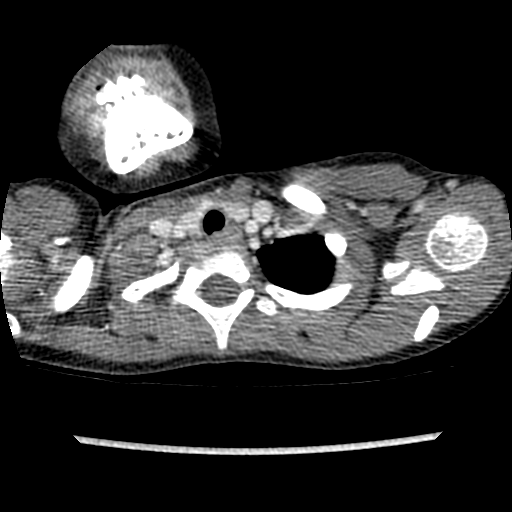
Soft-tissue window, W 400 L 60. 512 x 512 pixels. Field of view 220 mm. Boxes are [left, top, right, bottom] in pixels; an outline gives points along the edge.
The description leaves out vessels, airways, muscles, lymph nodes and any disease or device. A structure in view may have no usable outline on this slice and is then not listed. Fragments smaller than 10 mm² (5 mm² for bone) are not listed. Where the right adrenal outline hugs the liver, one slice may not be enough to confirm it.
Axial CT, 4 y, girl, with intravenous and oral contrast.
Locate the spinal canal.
Outline 217,274 228,276 235,284 235,299 229,305 217,307 211,306 208,305 201,296 201,288 205,280.
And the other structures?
- Esophagus: [218, 225, 242, 243]
- Left lung: outline 300,235 318,236 323,241 333,262 327,283 321,289 313,292 296,291 272,281 264,271 258,255 261,249 277,240
- Bones: [0, 234, 15, 279]; [9, 314, 19, 334]; outline 82,256 88,256 92,260 93,269 89,285 81,297 72,306 66,310 56,310 53,306 54,297 58,293 67,277 70,275 71,269; outline 135,74 147,82 147,86 142,87 150,96 174,108 191,123 192,133 185,142 154,154 123,174 114,171 107,161 104,138 108,132 109,118 105,105 97,103 95,97 108,80 115,83 120,75 131,78; outline 172,266 178,268 178,274 173,281 163,284 145,293 135,303 128,301 122,297 123,291 133,282 145,279 156,273 164,272; outline 224,252 238,254 249,272 249,277 240,283 220,272 214,272 195,289 196,294 213,307 233,304 240,293 247,289 253,290 253,295 231,324 225,347 220,348 215,332 207,320 197,310 188,305 180,302 175,303 173,297 184,280 188,268 194,266 201,269 206,259; [257, 298, 276, 315]; outline 269,284 301,295 313,295 334,287 338,284 350,284 351,287 344,297 336,304 322,310 311,310 298,307 291,308 282,305 266,291 265,288; outline 293,184 300,185 312,191 321,200 325,210 322,213 315,215 300,209 294,205 283,193 285,188; [325, 233, 346, 256]; [383, 261, 409, 278]; outline 416,268 419,268 422,272 427,271 437,278 439,278 443,284 443,287 437,290 432,289 421,291 418,293 407,293 402,295 392,293 392,287 403,281 406,276 413,269; [414, 305, 438, 341]; outline 449,214 460,217 467,216 473,219 473,223 480,225 487,237 485,250 477,262 464,269 454,271 439,265 426,248 430,231 436,226 438,220
- Skin surface: outline 141,43 178,46 203,68 211,85 219,121 220,163 227,170 264,170 345,154 385,151 407,156 439,170 472,174 491,182 510,207 510,294 479,324 445,345 412,359 358,370 321,371 262,363 222,363 151,375 115,376 65,369 27,357 18,347 1,306 4,302 0,282 0,230 4,211 1,206 18,184 65,172 61,140 64,101 78,72 109,48